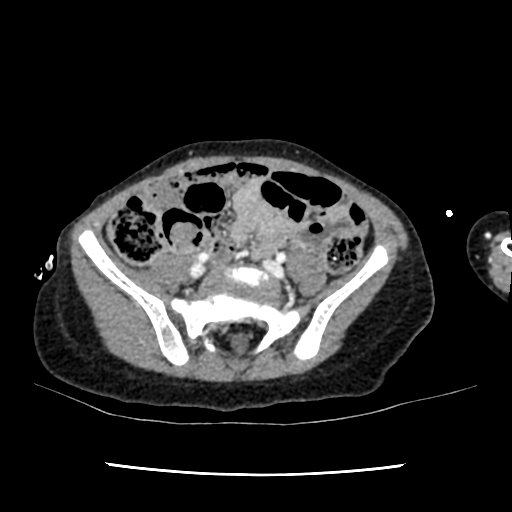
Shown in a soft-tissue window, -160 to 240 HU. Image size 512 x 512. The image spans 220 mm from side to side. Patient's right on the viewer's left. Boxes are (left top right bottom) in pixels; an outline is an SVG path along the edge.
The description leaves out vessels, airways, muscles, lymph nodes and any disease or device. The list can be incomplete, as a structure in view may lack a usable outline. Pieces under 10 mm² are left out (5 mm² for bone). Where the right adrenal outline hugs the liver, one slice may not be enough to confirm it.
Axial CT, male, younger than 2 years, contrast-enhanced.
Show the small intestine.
Outline M230 161H247L321 175L336 182L366 212L369 218L367 234L331 231L322 240L320 255L302 247L288 250L283 247L271 258L253 261L246 247L225 263L213 265L204 249L174 254L166 241L158 212L147 207L140 189L155 178Z.
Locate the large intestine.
Outline M136 193L145 202V207L156 213L166 244L164 251L144 266L131 265L122 260L110 244L105 231L106 223L112 214Z; (322 233 364 274).
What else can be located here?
Bones: outline M86 231H90L94 235L106 255L129 280L163 303L167 316L178 332L186 351L187 359L184 363L176 364L166 357L160 348L154 326L145 310L130 294L112 281L85 251L79 238Z; outline M222 294L261 306H270L281 313L295 312L299 318L289 331L262 349L259 346L268 331V324L264 320L252 316L208 322L198 335L192 337L188 333L183 316L173 307L172 303L175 300H181L189 304L200 300H209Z; (232 268 259 284); outline M379 246L386 252L387 261L385 264L362 282L335 308L327 321L316 353L306 359L300 358L295 352L296 346L309 326L317 307L353 278Z; (501 238 511 255)
Skin surface: outline M222 140H283L298 144L384 194L413 225L433 284V307L425 326L372 391L355 397L285 403L245 411L152 407L116 401L71 387L53 376L40 360L34 341V312L45 278L58 266V240L64 229L97 197L153 160L188 144Z; outline M492 214L510 218L508 222L511 236L510 291H498L489 287L476 274L468 257V238L472 229L480 220Z